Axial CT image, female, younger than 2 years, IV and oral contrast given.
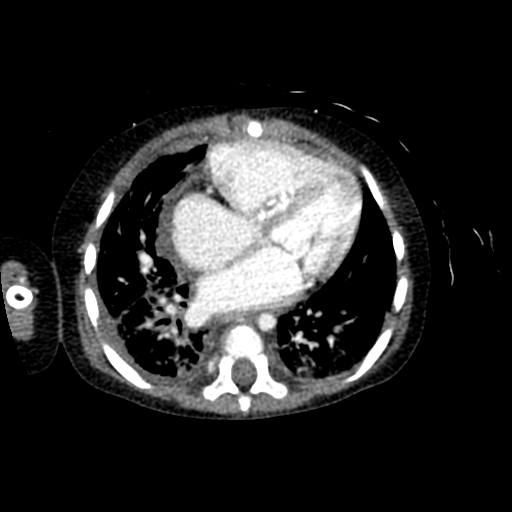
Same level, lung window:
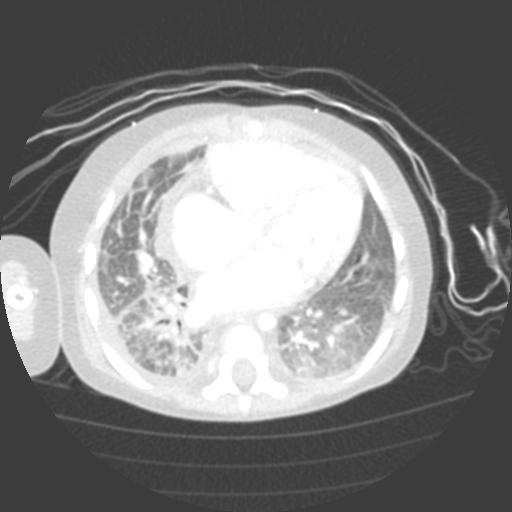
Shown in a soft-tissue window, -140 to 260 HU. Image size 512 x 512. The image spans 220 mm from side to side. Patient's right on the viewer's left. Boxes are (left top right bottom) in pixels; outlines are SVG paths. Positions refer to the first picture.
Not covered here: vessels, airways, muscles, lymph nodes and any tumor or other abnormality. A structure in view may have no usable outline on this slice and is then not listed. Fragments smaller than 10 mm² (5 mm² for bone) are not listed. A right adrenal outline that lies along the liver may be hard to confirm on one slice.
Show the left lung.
Outline M367 192L389 229L396 266L395 287L380 330L365 354L349 367L328 368L315 359L313 352L317 344L301 330L293 333L287 342H280L278 325L284 315L300 308L339 267L355 239Z.
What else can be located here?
- Right lung: outline M196 144L206 146L205 157L169 208L159 243L161 253L173 267L177 278L187 286V292L162 295L157 300L155 316L168 337L180 338L202 332L203 346L193 366L173 377H166L139 367L118 337L96 288L98 242L106 220L134 174L160 154Z
- Heart: outline M246 138L289 142L348 168L355 176L361 193L357 227L345 255L332 273L294 301L265 309L198 315L190 273L172 245V208L179 197L196 188L205 178L207 156L215 145Z
- Esophagus: (215 312 256 327)
- Spinal canal: (229 359 257 385)
- Bones: (6 285 32 308); (84 244 95 273); (85 289 98 325); (96 193 113 226); outline M105 344L110 347L136 372L143 381L149 384L150 386L148 388L139 387L123 376L115 368L106 355L104 351Z; outline M244 325L249 327L258 336L261 344L259 352L266 358L268 374L275 382L285 387L286 393L280 398L274 397L264 391L253 393L251 388L256 381L257 370L254 363L244 355L235 357L231 365L230 376L238 390L237 393L227 391L221 393L213 400L206 398L204 396V389L218 378L220 374V361L224 356L229 354L226 346L231 331L238 326Z; (239 396 249 410); (248 122 260 135); outline M387 330H390L389 338L385 347L377 358L357 378L347 380L357 372L380 336Z; outline M363 169L370 174L375 182L382 197L383 206H380L375 199L366 180V177L363 173Z; (393 232 404 259); (394 277 407 309)
- Skin surface: outline M193 104L311 108L358 128L391 158L421 214L430 250L431 277L418 343L406 363L390 378L338 402L300 413L262 419L215 420L163 413L116 397L94 387L62 361L37 368L24 360L1 305L4 301L0 282L1 238L45 239L78 173L106 140L148 116Z